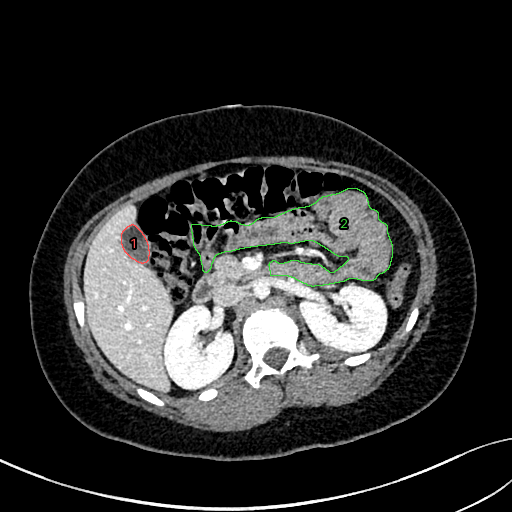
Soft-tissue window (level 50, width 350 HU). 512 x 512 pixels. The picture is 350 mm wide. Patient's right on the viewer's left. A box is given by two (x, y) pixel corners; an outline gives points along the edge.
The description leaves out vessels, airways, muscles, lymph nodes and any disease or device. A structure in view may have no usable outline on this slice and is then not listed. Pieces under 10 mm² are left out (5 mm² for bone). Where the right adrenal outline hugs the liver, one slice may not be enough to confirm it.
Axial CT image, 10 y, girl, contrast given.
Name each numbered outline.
1: gallbladder
2: small intestine
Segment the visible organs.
- Spinal canal: (263, 346)-(288, 369)
- Liver: outline (130, 204) (135, 206) (135, 217) (119, 232) (120, 249) (130, 260) (153, 273) (174, 308) (161, 341) (161, 362) (170, 386) (167, 392) (146, 387) (115, 367) (98, 346) (86, 322) (83, 277) (90, 246) (103, 225)
- Gallbladder: (121, 224)-(149, 263)
- Pancreas: (214, 254)-(244, 278)
- Duodenum: outline (215, 272) (222, 274) (229, 280) (218, 286) (208, 299) (204, 301) (194, 300) (192, 298) (192, 293) (197, 282) (202, 277); (242, 268)-(266, 282)
- Small intestine: outline (347, 188) (363, 191) (369, 206) (387, 225) (392, 257) (388, 269) (375, 279) (349, 278) (311, 286) (287, 275) (270, 275) (268, 264) (272, 260) (319, 264) (333, 272) (348, 259) (312, 240) (225, 251) (214, 257) (207, 272) (202, 270) (200, 256) (193, 245) (191, 224) (215, 226) (231, 220) (248, 225) (261, 217) (274, 217) (308, 206) (322, 196)
- Large intestine: outline (270, 163) (336, 172) (341, 175) (342, 184) (339, 189) (321, 193) (303, 204) (273, 214) (262, 214) (246, 222) (233, 217) (213, 223) (190, 221) (187, 265) (193, 282) (185, 300) (175, 305) (150, 266) (150, 242) (136, 220) (142, 202) (152, 196) (163, 195) (171, 183) (181, 178) (218, 175) (252, 164); (385, 262)-(412, 310)
- Right kidney: outline (198, 304) (207, 307) (210, 322) (196, 334) (197, 342) (206, 345) (227, 330) (232, 336) (234, 349) (230, 365) (218, 378) (199, 389) (189, 390) (178, 385) (166, 371) (164, 342) (174, 321) (188, 308)
- Left kidney: outline (347, 285) (360, 286) (376, 292) (383, 299) (387, 309) (387, 322) (380, 339) (371, 348) (360, 352) (347, 352) (320, 342) (311, 332) (299, 307) (303, 300) (312, 300) (329, 307) (339, 322) (347, 322) (351, 313) (350, 306) (339, 294) (340, 289)
- Skeleton: (74, 302)-(84, 325); (138, 389)-(163, 405); (199, 389)-(217, 400); outline (276, 308) (290, 318) (297, 327) (296, 349) (306, 356) (314, 354) (319, 356) (311, 362) (309, 367) (299, 364) (283, 373) (263, 375) (259, 379) (259, 386) (254, 387) (245, 378) (252, 368) (252, 357) (244, 343) (244, 324) (258, 310) (274, 310) with a hole (274, 345) (285, 347) (290, 351) (280, 372) (262, 361) (265, 351); (345, 354)-(369, 365); (406, 309)-(417, 331)
- Outer skin contour: outline (262, 104) (323, 114) (357, 128) (403, 158) (447, 199) (463, 226) (475, 267) (475, 316) (461, 363) (443, 392) (412, 417) (354, 441) (305, 449) (283, 457) (241, 462) (214, 461) (158, 453) (104, 437) (83, 425) (62, 404) (46, 379) (36, 353) (30, 322) (30, 272) (48, 219) (80, 170) (125, 134) (178, 114) (227, 105)